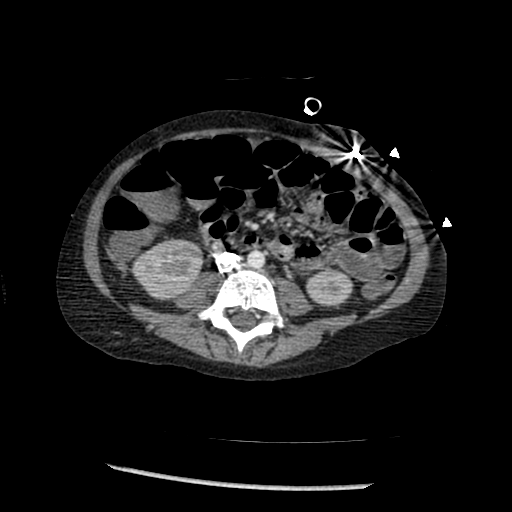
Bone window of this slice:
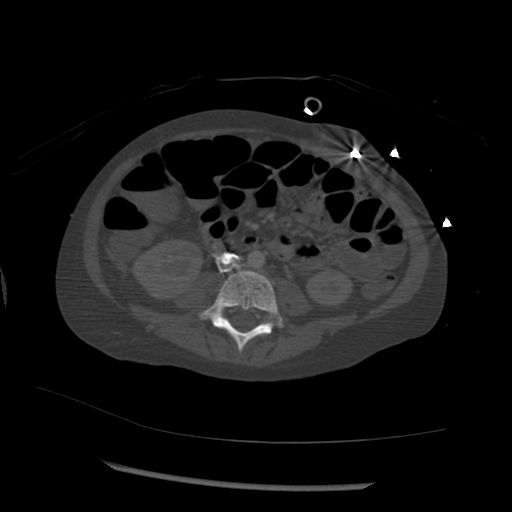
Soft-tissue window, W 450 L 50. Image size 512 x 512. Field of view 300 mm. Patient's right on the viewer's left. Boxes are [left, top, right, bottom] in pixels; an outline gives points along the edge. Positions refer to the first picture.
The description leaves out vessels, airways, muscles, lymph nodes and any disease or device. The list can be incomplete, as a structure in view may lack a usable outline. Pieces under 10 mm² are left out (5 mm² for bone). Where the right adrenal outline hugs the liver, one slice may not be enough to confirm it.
CT, axial slice, 6 y, girl, with intravenous and oral contrast.
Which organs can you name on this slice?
Duodenum, small intestine, large intestine, right kidney and left kidney.
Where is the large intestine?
Outline 220,133 248,140 253,145 249,159 217,179 219,195 211,205 195,208 182,197 177,217 165,226 163,234 141,247 127,261 127,272 124,273 113,264 104,249 112,234 101,225 104,205 117,190 120,178 146,152 157,150 168,140; outline 387,272 394,272 397,275 397,281 393,289 380,299 366,299 361,294 362,287 366,283 378,279.
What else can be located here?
- Duodenum: outline 248,233 265,236 268,239 267,244 257,248 243,248 241,246 242,240 244,236
- Small intestine: outline 267,139 300,145 347,172 387,203 397,214 406,237 401,263 364,281 336,266 323,267 303,276 294,273 269,248 275,235 284,233 315,247 330,246 350,235 348,232 307,227 293,218 293,206 302,204 308,196 305,189 283,191 274,207 268,210 259,210 251,200 247,200 240,210 238,231 208,246 196,231 198,213 218,201 222,180 250,162 256,144
- Right kidney: outline 168,240 185,240 195,244 201,250 202,262 197,276 185,290 169,299 157,299 138,280 133,271 133,265 142,254
- Left kidney: outline 324,270 334,270 340,272 346,275 351,280 352,290 347,298 341,303 334,305 324,305 314,301 310,297 306,283 308,279
- Skeleton: outline 240,270 256,272 269,281 282,324 279,326 277,324 278,319 273,314 257,307 251,306 247,309 240,305 224,307 222,315 240,332 249,331 267,321 273,322 270,333 257,335 248,340 240,351 236,341 225,329 216,327 209,317 203,319 199,315 215,302 228,277
- Outer skin contour: outline 210,110 249,110 289,119 309,118 340,126 354,132 384,158 413,189 439,230 447,260 447,280 443,304 435,322 420,335 381,349 346,367 274,381 228,379 173,365 129,361 101,351 78,335 60,308 56,270 66,229 82,195 121,150 149,130